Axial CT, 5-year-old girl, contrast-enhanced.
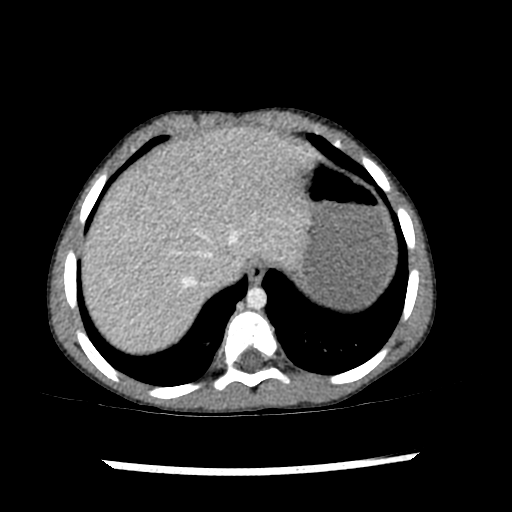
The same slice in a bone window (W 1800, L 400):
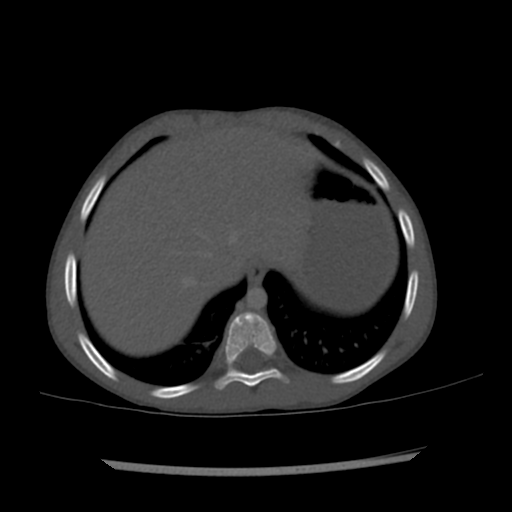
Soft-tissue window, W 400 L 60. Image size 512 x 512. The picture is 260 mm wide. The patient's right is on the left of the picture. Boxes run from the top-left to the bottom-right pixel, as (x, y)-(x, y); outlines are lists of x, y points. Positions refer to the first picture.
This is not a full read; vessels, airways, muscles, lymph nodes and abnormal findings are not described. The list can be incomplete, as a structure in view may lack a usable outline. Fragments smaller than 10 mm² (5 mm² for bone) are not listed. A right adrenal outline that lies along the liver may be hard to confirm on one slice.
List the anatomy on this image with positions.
- Vertebral canal: (241, 349)-(262, 372)
- Right lung: outline (243, 278) (247, 289) (235, 304) (209, 366) (201, 376) (187, 383) (153, 385) (116, 369) (95, 347) (82, 319) (81, 299) (94, 327) (108, 344) (127, 355) (152, 355) (177, 344) (189, 331) (205, 303); outline (158, 137) (162, 137) (164, 139) (132, 160) (146, 144); area 15.3 cm²
- Left lung: outline (397, 230) (407, 256) (407, 285) (399, 319) (387, 340) (367, 360) (339, 373) (317, 373) (296, 365) (284, 351) (266, 312) (268, 296) (262, 285) (266, 273) (276, 270) (283, 274) (315, 306) (342, 315) (358, 314) (371, 307) (394, 278) (399, 261); outline (311, 134) (324, 138) (334, 147) (356, 162) (369, 175) (371, 181) (367, 181) (359, 175) (337, 164) (326, 156) (310, 141) (308, 136); area 24.6 cm²
- Esophagus: (247, 261)-(265, 283)
- Liver: outline (233, 127) (274, 132) (298, 140) (313, 151) (315, 161) (301, 177) (301, 194) (310, 216) (301, 261) (294, 266) (266, 259) (248, 261) (236, 278) (219, 278) (212, 293) (202, 301) (187, 327) (174, 341) (146, 352) (126, 351) (101, 330) (88, 307) (84, 291) (82, 253) (100, 206) (115, 183) (148, 154) (187, 138); area 89.7 cm²
- Stomach: outline (320, 157) (378, 194) (395, 239) (395, 260) (386, 284) (367, 306) (357, 311) (343, 311) (325, 305) (306, 295) (294, 281) (312, 232) (312, 211) (303, 183); area 28.2 cm²
- Bone: (63, 252)-(76, 307); outline (78, 332) (85, 335) (98, 353) (114, 370) (117, 378) (116, 381) (102, 373) (89, 360) (78, 340); outline (103, 175) (105, 175) (104, 183) (91, 209) (82, 222) (80, 220) (81, 206) (92, 186); (150, 384)-(198, 398); outline (244, 312) (258, 314) (266, 321) (275, 342) (275, 349) (271, 355) (267, 355) (250, 344) (238, 355) (231, 366) (238, 371) (248, 374) (275, 368) (288, 379) (287, 383) (281, 379) (270, 377) (253, 386) (248, 386) (240, 381) (232, 381) (222, 389) (215, 387) (215, 382) (228, 371) (225, 345) (229, 325) (237, 315); outline (383, 350) (385, 350) (386, 352) (381, 361) (373, 369) (359, 379) (345, 383) (332, 382) (332, 377) (360, 366); (363, 158)-(389, 190); (398, 208)-(414, 247); (404, 270)-(418, 318)
- Body surface (skin): outline (271, 107) (303, 110) (339, 125) (389, 170) (411, 199) (427, 237) (435, 276) (435, 310) (425, 339) (407, 359) (355, 395) (322, 407) (268, 409) (234, 415) (186, 415) (120, 397) (69, 361) (56, 343) (48, 320) (46, 291) (50, 261) (75, 200) (111, 149) (130, 131) (155, 116) (179, 110) (246, 111)